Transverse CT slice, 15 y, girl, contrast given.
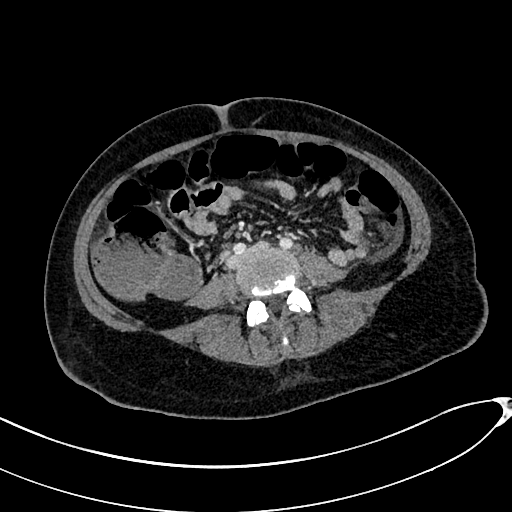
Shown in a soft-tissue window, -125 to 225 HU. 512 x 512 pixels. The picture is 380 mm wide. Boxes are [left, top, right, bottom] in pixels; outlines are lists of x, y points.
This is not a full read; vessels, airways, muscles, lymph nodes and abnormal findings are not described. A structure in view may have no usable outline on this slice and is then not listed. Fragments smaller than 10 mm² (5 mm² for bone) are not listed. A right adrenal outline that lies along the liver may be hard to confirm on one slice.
On this slice:
Small intestine: outline 200,146 206,147 209,151 207,162 211,178 229,186 239,186 245,191 243,196 230,206 228,213 218,215 210,211 207,214 206,219 216,222 218,226 218,230 211,235 199,235 191,231 178,218 171,216 166,207 167,198 175,191 184,187 194,191 197,188 188,176 187,161 190,152; outline 268,178 284,180 291,184 295,189 295,195 293,199 286,200 280,195 261,191 256,188 253,184 253,182 257,180; outline 334,177 338,177 341,180 343,188 340,191 330,191 323,197 319,197 317,195 317,189 328,180; outline 339,196 341,196 343,201 348,206 361,215 364,222 363,235 369,245 365,256 343,266 339,266 333,263 328,258 328,251 331,248 351,249 354,247 352,243 343,239 339,234 340,230 346,230 349,227 349,224 342,213 338,201
Large intestine: outline 170,157 183,163 185,182 173,191 149,188 149,196 171,232 174,249 189,255 199,264 202,283 193,296 182,301 164,299 153,293 147,293 145,300 138,303 119,300 106,293 94,277 90,265 90,240 102,230 104,207 117,185 128,177 138,178 153,165; outline 232,133 263,133 282,141 330,143 347,154 348,164 342,172 335,175 322,175 309,170 297,179 290,179 283,176 274,164 259,173 238,180 223,179 210,167 210,152 219,136; outline 365,167 371,167 381,172 392,183 399,195 402,206 401,219 396,232 389,239 386,239 382,235 380,221 376,215 358,211 350,206 343,197 344,191 357,181 360,171
Bones: outline 256,300 259,300 264,304 268,316 264,321 258,324 254,324 252,326 248,324 247,311 250,303; outline 290,275 294,277 294,286 305,294 310,305 309,311 306,311 301,308 299,309 299,311 294,311 289,308 291,305 286,301 292,291 290,289 286,289 276,293 272,291 268,294 262,295 255,295 252,292 252,290 255,287 261,291 272,290 277,285 275,282 278,280 284,280 287,276
Skin surface: outline 260,97 309,102 351,118 402,148 439,181 461,211 473,237 475,270 487,299 485,325 469,346 413,373 276,416 199,419 130,409 111,403 64,372 48,334 44,282 50,243 62,209 96,158 137,125 181,106 227,104